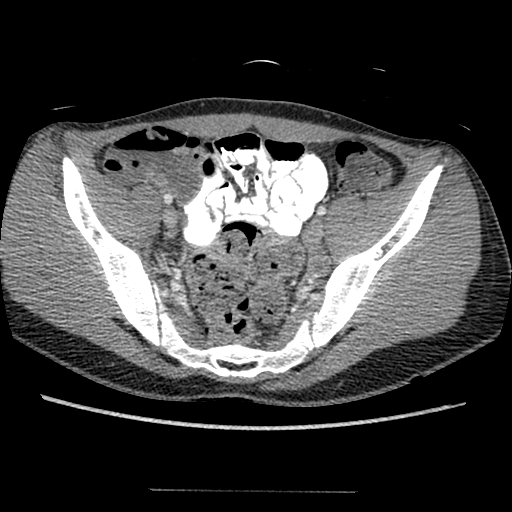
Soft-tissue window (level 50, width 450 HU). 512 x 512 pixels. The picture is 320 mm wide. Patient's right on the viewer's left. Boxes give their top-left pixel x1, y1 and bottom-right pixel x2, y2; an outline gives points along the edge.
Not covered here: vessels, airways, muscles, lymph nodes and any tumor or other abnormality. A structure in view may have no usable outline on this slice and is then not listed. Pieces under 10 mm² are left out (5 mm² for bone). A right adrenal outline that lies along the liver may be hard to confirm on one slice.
Transverse CT slice, girl, 16 years old, with intravenous and oral contrast.
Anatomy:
Large intestine at outline [149, 124, 180, 130, 188, 139, 184, 145, 173, 151, 180, 155, 197, 153, 200, 156, 199, 188, 187, 203, 175, 200, 160, 171, 152, 172, 141, 181, 125, 185, 109, 180, 103, 173, 103, 159, 109, 146, 121, 136]; outline [232, 221, 248, 221, 273, 232, 296, 237, 306, 255, 300, 270, 286, 281, 285, 307, 274, 323, 266, 324, 249, 312, 232, 308, 203, 317, 192, 304, 184, 277, 186, 260, 192, 251, 210, 244, 224, 225]; outline [342, 139, 359, 140, 384, 159, 391, 166, 388, 180, 380, 187, 368, 191, 354, 192, 338, 189, 336, 181, 338, 169, 334, 160, 333, 146]. The small intestine is at outline [232, 132, 254, 132, 266, 139, 302, 142, 325, 166, 329, 185, 297, 234, 281, 233, 240, 218, 224, 223, 203, 246, 197, 247, 183, 238, 186, 222, 183, 208, 198, 196, 204, 174, 199, 152, 178, 151, 191, 137, 210, 138]. The rectum is at outline [224, 311, 239, 312, 245, 314, 250, 318, 254, 327, 254, 335, 249, 341, 229, 340, 221, 343, 215, 343, 206, 338, 203, 331, 205, 320, 212, 315]. The bones are at outline [66, 158, 78, 170, 100, 223, 117, 241, 136, 253, 150, 283, 157, 289, 162, 310, 178, 335, 187, 345, 199, 350, 238, 344, 274, 352, 294, 338, 304, 321, 311, 329, 314, 314, 322, 306, 328, 281, 337, 266, 346, 257, 363, 252, 379, 241, 399, 219, 428, 173, 437, 166, 441, 171, 420, 228, 381, 265, 344, 325, 324, 344, 311, 348, 298, 363, 286, 370, 276, 373, 266, 370, 245, 377, 219, 375, 204, 367, 187, 365, 163, 345, 150, 341, 128, 321, 109, 289, 93, 248, 67, 211, 62, 168] with a hole [219, 359, 235, 363, 255, 361, 257, 365, 235, 372, 220, 367, 216, 362]. The skin surface is at outline [213, 97, 305, 104, 394, 134, 438, 140, 458, 150, 485, 187, 510, 249, 510, 297, 495, 337, 468, 355, 395, 389, 355, 401, 317, 407, 287, 407, 242, 399, 168, 401, 141, 397, 93, 381, 21, 342, 12, 330, 1, 297, 0, 229, 1, 213, 12, 178, 30, 138, 55, 122, 103, 122, 186, 100].